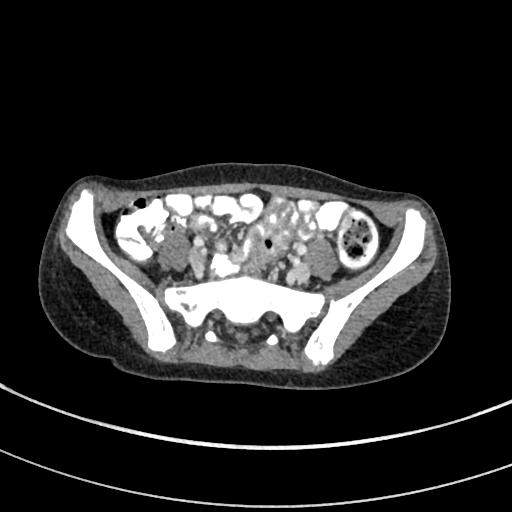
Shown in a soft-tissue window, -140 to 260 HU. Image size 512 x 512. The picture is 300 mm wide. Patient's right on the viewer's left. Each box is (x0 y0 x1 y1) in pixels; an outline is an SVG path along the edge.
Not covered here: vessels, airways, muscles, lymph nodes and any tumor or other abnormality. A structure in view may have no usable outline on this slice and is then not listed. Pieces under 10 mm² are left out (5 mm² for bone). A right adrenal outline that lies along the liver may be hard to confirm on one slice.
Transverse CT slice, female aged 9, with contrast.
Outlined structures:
Small intestine: outline M169 193H252L263 203L272 196H281L312 199L321 204L327 200H342L350 205L331 236L318 235L306 242L293 241L281 255L274 240L267 235L256 242L237 273L226 278H214L209 270L214 242L224 238L241 244L248 226L237 222L227 228L221 226L215 233L169 235L170 210L164 203Z; 28.6 cm². Large intestine at outline M151 194H161L164 197L162 203L168 211L167 226L163 240L152 261L141 266L128 259L121 252L114 237V224L122 207L137 197Z; outline M266 237H269L272 240L277 250V256L259 273H243L242 269L249 260L253 249L262 239Z; (335 207 380 270); 20.5 cm². Bones: outline M83 190H86L93 198V221L100 247L117 268L157 301L169 322L175 342L165 351L153 350L148 346V331L145 322L137 304L123 283L75 244L66 233L72 206L80 198Z; outline M243 276L300 292L320 294L324 301L319 313L308 317L293 332L285 328L281 316L272 310L265 311L251 322H234L219 308H214L198 325L193 326L179 311L172 309L164 298L168 288Z; (205 331 216 341); (267 335 277 345); outline M409 209L419 212L425 222L420 252L403 269L364 296L352 310L337 335L333 344V356L325 364L321 362L315 364L304 350L312 334L326 316L330 302L341 299L363 286L386 266L401 241L406 211Z. Skin surface at outline M221 162L304 166L370 188L405 192L422 199L432 209L443 233L451 282L447 324L432 353L409 371L385 381L350 389L304 391L239 383L144 379L86 355L65 341L42 307L38 271L48 228L66 191L86 176L144 178Z.